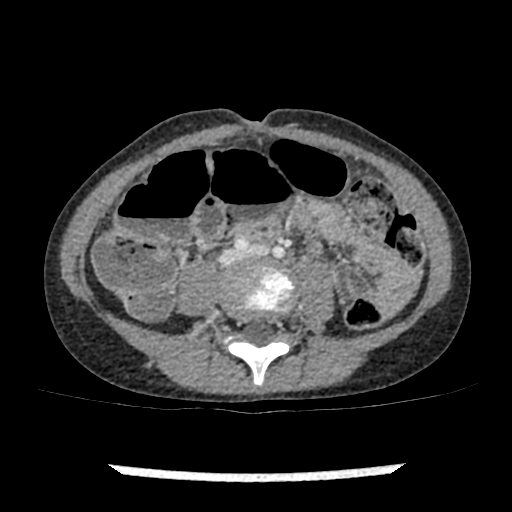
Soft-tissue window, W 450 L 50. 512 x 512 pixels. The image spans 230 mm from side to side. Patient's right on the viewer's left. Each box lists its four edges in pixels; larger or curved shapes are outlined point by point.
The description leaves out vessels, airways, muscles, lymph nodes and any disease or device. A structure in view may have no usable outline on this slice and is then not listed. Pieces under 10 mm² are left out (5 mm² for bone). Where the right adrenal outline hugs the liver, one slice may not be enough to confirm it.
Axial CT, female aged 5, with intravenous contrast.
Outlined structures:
| Organ or tissue | Where |
|---|---|
| Large bowel | outline (194, 147) (242, 147) (259, 152) (285, 178) (294, 199) (281, 212) (238, 221) (227, 240) (224, 204) (210, 192) (205, 195) (191, 213) (189, 243) (172, 246) (178, 275) (175, 300) (169, 315) (156, 323) (139, 321) (130, 317) (122, 300) (98, 281) (91, 257) (92, 244) (111, 227) (112, 212) (130, 185) (160, 158) (179, 149); left=304, top=226, right=322, bottom=255; outline (363, 175) (378, 178) (390, 185) (398, 201) (413, 215) (426, 247) (425, 261) (417, 271) (411, 271) (395, 252) (354, 236) (352, 220) (343, 200) (348, 188); left=344, top=296, right=383, bottom=330 |
| Small bowel | left=192, top=195, right=224, bottom=242; left=233, top=213, right=284, bottom=244; outline (279, 136) (340, 156) (349, 174) (341, 205) (351, 221) (352, 237) (396, 255) (411, 273) (423, 270) (422, 281) (414, 296) (391, 318) (386, 319) (379, 303) (365, 295) (357, 294) (348, 304) (340, 304) (334, 291) (331, 264) (338, 261) (348, 265) (352, 261) (354, 248) (349, 243) (324, 239) (312, 224) (303, 228) (290, 225) (302, 196) (295, 192) (267, 154) (270, 142) |
| Bone | outline (234, 342) (246, 342) (257, 348) (264, 347) (272, 342) (283, 342) (287, 344) (289, 348) (284, 354) (278, 355) (267, 365) (261, 384) (256, 384) (254, 383) (254, 374) (249, 364) (241, 357) (231, 353) (228, 349) (228, 346); outline (264, 277) (278, 293) (279, 296) (284, 297) (282, 299) (278, 299) (275, 304) (275, 307) (271, 309) (261, 309) (255, 304) (247, 306) (250, 300) (249, 297) (255, 294) (257, 292) (256, 290) (264, 289) (264, 285) (261, 282) (261, 280) |
| Body surface (skin) | outline (212, 109) (253, 118) (283, 109) (333, 114) (392, 144) (430, 175) (459, 219) (470, 264) (469, 294) (463, 317) (452, 340) (433, 362) (398, 383) (356, 395) (300, 401) (212, 403) (171, 400) (128, 391) (95, 375) (70, 353) (50, 318) (44, 287) (46, 249) (57, 218) (78, 188) (102, 164) (147, 130) (179, 114) |